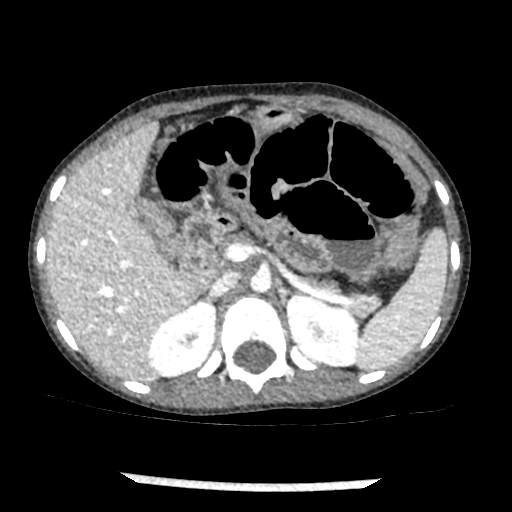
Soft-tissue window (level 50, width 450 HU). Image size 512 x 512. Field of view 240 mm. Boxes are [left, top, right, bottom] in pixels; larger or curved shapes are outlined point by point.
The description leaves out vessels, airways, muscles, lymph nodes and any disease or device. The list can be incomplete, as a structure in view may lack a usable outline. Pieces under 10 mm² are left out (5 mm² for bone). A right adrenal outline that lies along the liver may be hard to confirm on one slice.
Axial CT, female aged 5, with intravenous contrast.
Structures:
Vertebral canal: [235, 341, 272, 371]. The liver is at outline 149,122 157,122 159,129 145,161 137,193 136,214 159,256 187,281 205,289 151,332 146,343 146,358 157,376 151,380 135,380 100,367 68,330 51,288 47,238 56,204 74,174 108,146. Spleen: outline 435,227 440,227 445,234 447,265 443,293 433,319 416,344 397,361 374,369 359,367 358,349 365,326 389,304 410,277 422,246. Stomach: [217, 170, 232, 208]; [252, 106, 297, 136]. Pancreas at [218, 232, 256, 253]; outline 295,274 332,280 339,285 340,291 331,292 313,288 297,278 294,275; [342, 302, 370, 315]. Duodenum at outline 192,212 228,214 239,223 235,228 224,232 207,249 201,277 197,283 189,280 180,270 180,260 186,245 183,227 186,219. Small bowel: outline 313,113 338,117 366,133 395,160 413,188 418,211 410,225 395,228 370,217 381,243 381,263 369,279 357,280 338,269 324,273 305,272 291,265 236,214 233,200 224,187 225,168 211,174 208,187 191,206 174,209 160,201 152,173 161,148 173,136 216,116 238,115 249,118 257,135 263,139. Large bowel at outline 141,196 151,200 166,210 173,217 177,231 183,240 183,248 178,258 169,261 158,251 141,216 138,213 138,200; outline 376,138 379,138 389,143 400,151 412,163 428,183 429,188 427,192 427,199 423,203 420,203 417,200 414,186 400,163 389,151 378,142; [379, 214, 421, 268]. The right adrenal is at [201, 297, 216, 301]. The left adrenal is at [276, 278, 293, 306]. Right kidney: outline 200,302 207,302 215,309 214,336 207,356 199,365 184,373 173,376 163,376 157,373 148,358 148,344 152,334 163,323. Left kidney at outline 295,295 307,296 329,306 337,306 352,316 357,327 354,363 348,366 326,365 307,356 296,346 290,333 286,312 288,300. Bone at [36, 238, 46, 263]; [50, 176, 65, 201]; [57, 319, 78, 349]; [124, 381, 149, 393]; [197, 349, 221, 377]; outline 247,297 263,300 276,314 285,331 285,362 293,372 292,375 284,374 267,379 257,392 244,381 230,377 220,341 220,332 229,309 with a hole 251,339 264,341 276,353 276,359 272,364 259,374 251,374 238,367 231,357 242,342; [290, 346, 316, 370]; [359, 370, 384, 383]; [420, 317, 440, 348]; [434, 180, 448, 204]; [450, 241, 459, 269]. Body surface (skin) at outline 270,82 318,82 358,93 404,123 438,160 457,191 469,233 469,275 457,317 442,344 418,369 394,385 346,405 194,416 157,411 127,401 74,367 56,346 40,317 30,284 28,245 32,218 42,189 55,168 77,145 119,111 142,98 193,86.